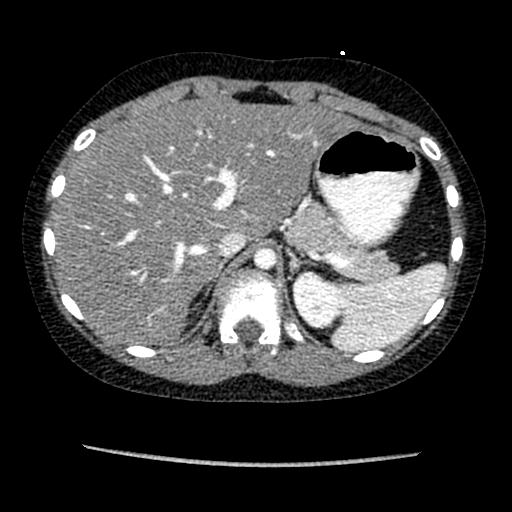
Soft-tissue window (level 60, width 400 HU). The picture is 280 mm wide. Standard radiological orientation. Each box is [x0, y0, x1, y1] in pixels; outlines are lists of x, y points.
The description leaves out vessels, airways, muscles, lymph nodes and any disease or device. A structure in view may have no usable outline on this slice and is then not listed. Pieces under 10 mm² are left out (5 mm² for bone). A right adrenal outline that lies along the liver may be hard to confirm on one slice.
Axial CT, 10-year-old boy, IV contrast given.
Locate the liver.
Outline 209,97 226,97 245,103 317,106 344,114 363,125 344,129 332,136 313,158 309,179 299,201 273,226 215,266 191,299 183,328 177,336 155,343 110,339 92,328 58,281 53,259 56,248 54,203 64,189 72,161 102,134 150,110.
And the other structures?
Spinal canal: outline 245,321 254,322 261,327 260,333 254,339 244,339 236,332 236,326
Spleen: outline 430,263 444,266 443,284 435,299 408,330 391,342 372,349 345,351 332,343 332,335 342,322 338,289 341,284 370,284
Stomach: outline 356,130 374,132 405,144 415,152 420,164 419,181 403,219 387,240 374,246 355,245 344,236 316,180 315,165 323,149 338,136
Pancreas: outline 308,200 316,202 327,212 350,246 357,250 373,248 387,253 397,262 399,271 379,279 359,281 340,273 320,255 291,245 286,233 303,203
Left adrenal gland: outline 285,246 287,246 298,258 315,261 317,262 317,264 299,264 296,267 292,278 288,279 290,269 290,258 284,250
Left kidney: outline 307,271 314,272 322,277 338,294 339,312 330,324 322,328 314,327 306,323 301,317 294,302 294,282 301,273
Skeleton: [43, 228, 55, 254]; [51, 175, 65, 196]; [61, 294, 82, 319]; [74, 129, 95, 150]; [127, 345, 154, 357]; outline 242,276 256,280 258,283 265,280 272,284 271,287 275,290 279,301 277,312 279,339 277,343 261,343 259,338 264,331 263,324 249,316 232,327 237,336 234,343 222,341 220,324 224,308 222,305 223,296 227,291 226,287 230,285 236,287; [286, 323, 302, 340]; [354, 349, 383, 362]; [420, 138, 440, 159]; [423, 298, 443, 323]; [446, 185, 458, 206]; [451, 237, 462, 260]
Outer skin contour: outline 181,52 220,52 268,59 325,56 357,60 404,80 435,110 477,184 485,215 485,247 469,307 449,343 424,369 392,387 356,397 291,403 196,402 143,395 113,387 83,371 58,347 36,307 22,251 22,219 32,177 55,137 103,85 140,62